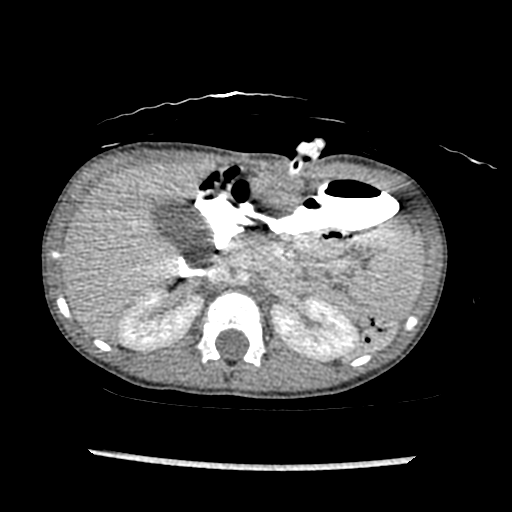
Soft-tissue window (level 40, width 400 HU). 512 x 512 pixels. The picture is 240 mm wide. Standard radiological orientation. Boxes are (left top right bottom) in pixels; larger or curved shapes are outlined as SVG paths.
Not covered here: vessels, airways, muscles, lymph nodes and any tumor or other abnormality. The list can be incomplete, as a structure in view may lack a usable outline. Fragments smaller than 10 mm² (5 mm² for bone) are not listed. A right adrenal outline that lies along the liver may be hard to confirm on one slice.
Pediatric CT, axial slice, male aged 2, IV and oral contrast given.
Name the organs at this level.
Spinal canal, liver, gallbladder, spleen, right kidney and left kidney.
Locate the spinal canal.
Outline M227 329H234L241 332L249 341V347L246 353L235 360L224 359L218 353L215 346L216 337L221 332Z.
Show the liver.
Outline M156 158L208 160L216 164L189 197L160 198L152 204L151 225L176 252L180 273L169 285L153 283L144 287L121 307L114 320L115 342L111 343L84 329L70 307L61 274L64 235L81 201L100 177L119 166Z.
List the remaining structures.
- Gallbladder: outline M161 199L185 200L194 205L208 220L213 231L215 244V259L212 263L203 266L187 265L177 251L156 231L151 221V212L154 203Z
- Spleen: outline M417 231L421 233L424 242V269L420 273L406 260L401 248L402 243L410 238Z
- Right kidney: outline M152 286H161L170 292L159 309L160 313L167 312L185 296L195 292L204 296L203 308L185 335L174 345L149 352L130 349L118 341L116 335L118 318L137 295Z
- Left kidney: outline M307 296H315L335 306L352 322L360 336L357 346L352 351L332 361L322 362L305 357L282 342L272 323V304L297 303Z
- Bones: (52 252 59 257); (57 298 69 316); (95 339 110 350); outline M230 294L250 299L259 313L258 321L261 327V341L264 351L259 357L258 366L244 359L250 344L249 340L240 329L235 327H228L217 334L214 345L219 357L217 359H208L204 362L202 360L203 353L198 345L204 335V324L208 321V310L216 300Z; (351 356 369 365); (406 317 416 329)
- Skin surface: outline M138 140L179 141L238 152L276 153L292 161L290 167L294 173L308 160L319 161L338 153L355 154L378 160L409 176L435 208L447 252L439 301L419 340L396 364L365 383L340 393L299 400H260L147 389L91 362L66 339L48 307L42 280L43 235L56 201L75 172L105 148Z